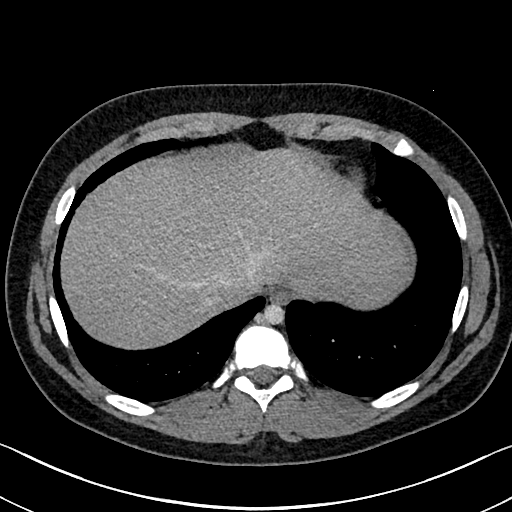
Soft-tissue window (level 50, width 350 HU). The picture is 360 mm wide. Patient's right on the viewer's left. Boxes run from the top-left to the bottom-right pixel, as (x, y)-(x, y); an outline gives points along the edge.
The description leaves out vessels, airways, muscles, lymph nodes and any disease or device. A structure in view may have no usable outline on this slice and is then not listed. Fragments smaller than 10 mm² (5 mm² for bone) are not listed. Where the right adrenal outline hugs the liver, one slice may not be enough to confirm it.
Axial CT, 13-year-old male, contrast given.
Structures:
| Label | Position |
|---|---|
| Spinal canal | (253, 366)-(273, 384) |
| Right lung | outline (58, 259) (59, 286) (72, 318) (92, 340) (127, 352) (167, 346) (250, 300) (261, 297) (264, 303) (239, 330) (227, 358) (208, 379) (174, 397) (154, 401) (136, 399) (105, 385) (78, 357) (56, 298) (54, 273); outline (70, 212) (70, 219) (66, 225) (66, 229) (62, 237) (60, 247) (58, 249) (60, 245) (61, 229); outline (159, 140) (173, 140) (177, 141) (181, 145) (138, 159) (122, 169) (112, 173) (90, 191) (87, 191) (79, 204) (72, 209) (74, 198) (78, 191) (98, 169) (131, 148) (135, 148) (141, 144) (147, 144) (149, 142) (157, 142); 51.4 cm² |
| Left lung | outline (375, 144) (418, 166) (441, 193) (459, 239) (461, 280) (447, 332) (429, 364) (392, 389) (376, 395) (355, 395) (321, 381) (304, 364) (288, 336) (286, 309) (291, 302) (300, 300) (310, 304) (326, 302) (350, 312) (369, 314) (389, 308) (414, 285) (420, 261) (418, 246) (408, 228) (375, 191) (379, 175) (373, 149); 94.4 cm² |
| Heart | outline (319, 154) (342, 154) (356, 159) (361, 164) (366, 174) (366, 187) (364, 192) (362, 193) (359, 191) (347, 178) (341, 174) (325, 165) (318, 163) (316, 161) (316, 157); 5.0 cm² |
| Esophagus | (271, 290)-(290, 304); 1.3 cm² |
| Liver | outline (226, 142) (243, 142) (260, 151) (274, 148) (294, 150) (345, 180) (374, 209) (391, 216) (402, 227) (417, 257) (412, 278) (399, 289) (372, 286) (341, 301) (304, 298) (288, 287) (275, 286) (231, 305) (197, 327) (156, 347) (123, 348) (100, 341) (72, 313) (60, 274) (62, 246) (78, 208) (96, 188) (142, 160) (182, 148); 245.7 cm² |
| Spleen | (342, 288)-(400, 310); 4.4 cm² |
| Bones | outline (50, 298) (54, 299) (59, 308) (65, 326) (67, 338) (66, 345) (61, 340) (52, 319) (50, 311); outline (70, 188) (73, 188) (74, 191) (71, 203) (62, 220) (59, 223) (57, 223) (55, 217) (58, 204) (62, 196); outline (111, 395) (118, 395) (135, 400) (148, 406) (153, 411) (146, 415) (136, 415) (129, 413) (111, 404) (106, 399) (107, 396); (214, 370)-(228, 386); outline (284, 375) (290, 378) (293, 384) (292, 386) (274, 395) (268, 401) (264, 411) (262, 410) (260, 404) (252, 396) (242, 391) (235, 385) (236, 379) (241, 376) (244, 376) (252, 383) (255, 389) (267, 390); (236, 326)-(289, 368); (296, 364)-(304, 377); outline (415, 383) (417, 384) (415, 390) (401, 401) (387, 407) (376, 407) (373, 405) (373, 402) (383, 395) (402, 386); (394, 140)-(411, 154); outline (449, 198) (452, 198) (461, 210) (466, 227) (466, 234) (464, 238) (459, 235) (456, 229) (448, 204); outline (464, 287) (467, 290) (467, 302) (465, 305) (463, 315) (457, 327) (453, 329) (454, 311) (460, 292) |
| Skin surface | outline (296, 82) (351, 84) (405, 98) (450, 127) (486, 170) (511, 218) (511, 344) (493, 380) (471, 406) (441, 423) (361, 453) (300, 465) (228, 467) (171, 459) (128, 447) (73, 422) (45, 397) (24, 366) (12, 338) (2, 290) (16, 216) (41, 160) (58, 137) (78, 119) (95, 107) (130, 92) (184, 84) |